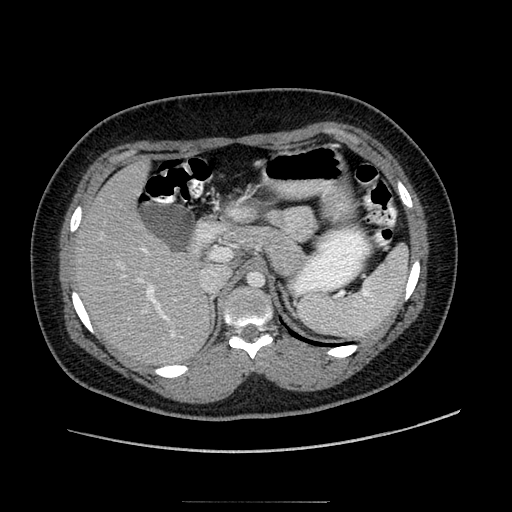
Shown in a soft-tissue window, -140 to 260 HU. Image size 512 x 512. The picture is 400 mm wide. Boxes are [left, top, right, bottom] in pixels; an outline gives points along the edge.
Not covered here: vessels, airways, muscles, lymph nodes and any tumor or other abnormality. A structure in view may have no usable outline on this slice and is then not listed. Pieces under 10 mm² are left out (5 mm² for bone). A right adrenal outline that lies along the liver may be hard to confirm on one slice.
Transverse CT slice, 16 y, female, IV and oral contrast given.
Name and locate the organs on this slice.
[{"structure": "liver", "location": ["outline 138,161 149,162 149,168 135,207 135,221 168,254 188,255 202,264 198,277 207,299 208,333 203,343 187,359 166,364 138,361 107,343 86,310 74,273 76,238 95,197 116,172"]},
{"structure": "gallbladder", "location": ["outline 152,202 177,204 187,208 193,214 193,229 183,253 174,254 167,251 139,223 137,218 138,209 143,204"]},
{"structure": "large intestine", "location": ["outline 191,156 205,158 212,167 211,178 199,197 192,200 182,199 174,202 160,200 142,202 140,200 146,181 158,162", "outline 362,162 370,162 377,168 380,176 390,187 395,200 397,223 391,240 383,246 377,245 374,239 375,227 367,220 368,207 364,203 364,189 354,177 355,168"]},
{"structure": "duodenum", "location": ["outline 206,217 218,218 223,223 224,230 202,251 200,255 195,257 191,255 189,250 190,241 196,224 201,219"]},
{"structure": "right adrenal gland", "location": ["[210, 296, 215, 331]"]},
{"structure": "stomach", "location": ["outline 235,201 253,201 257,203 263,203 265,206 261,211 260,216 256,220 248,223 236,223 229,220 225,214 226,207 230,203", "outline 319,146 333,148 344,162 357,220 369,239 371,252 362,270 348,284 331,291 296,296 289,293 286,281 312,252 318,237 330,224 317,195 282,199 266,187 261,169 264,162 278,152"]},
{"structure": "pancreas", "location": ["outline 242,226 264,226 273,228 285,234 300,247 302,251 300,262 289,273 279,273 273,267 266,251 262,247 258,245 242,246 234,241 230,233 231,231 234,228"]},
{"structure": "spinal canal", "location": ["outline 246,326 257,327 259,330 258,336 252,340 243,338 241,336 241,331"]},
{"structure": "small intestine", "location": ["outline 306,205 310,206 312,209 317,226 314,233 308,239 302,242 297,241 278,227 271,225 266,217 266,214 272,209 283,210 290,207"]},
{"structure": "left adrenal gland", "location": ["outline 280,285 286,293 289,304 295,313 296,318 293,317 289,312 284,303 279,288"]},
{"structure": "spleen", "location": ["outline 399,243 405,244 408,251 405,282 397,301 376,326 361,335 349,337 315,331 302,321 297,312 297,305 302,299 313,294 344,296 357,291 362,282"]},
{"structure": "skeleton", "location": ["outline 78,207 81,210 80,223 74,230 72,230 70,228 71,217", "outline 74,293 77,294 86,311 91,325 91,331 83,323 75,310 72,301 72,295", "outline 168,365 181,365 184,366 186,369 183,373 178,376 171,378 164,377 156,372 156,370", "[226, 316, 230, 321]", "outline 266,335 272,339 271,342 269,344 262,346 252,358 245,350 241,348 233,348 229,344 229,341 234,337 237,337 248,343 253,343 260,337", "outline 254,316 263,321 260,325 256,325 253,323 240,325 238,323 242,319", "outline 348,345 355,346 356,348 345,357 337,357 328,353 333,348", "outline 398,183 400,183 409,194 412,202 411,206 408,206 403,202 398,189", "outline 416,262 419,264 419,274 412,292 406,298 405,295 407,280 412,266"]},
{"structure": "outer skin contour", "location": ["outline 256,88 309,88 361,100 388,116 427,157 449,199 457,237 455,285 447,315 434,344 409,374 376,393 322,411 273,419 182,419 139,409 80,385 52,355 38,322 32,293 32,230 40,200 51,177 83,135 121,110 173,96"]}]